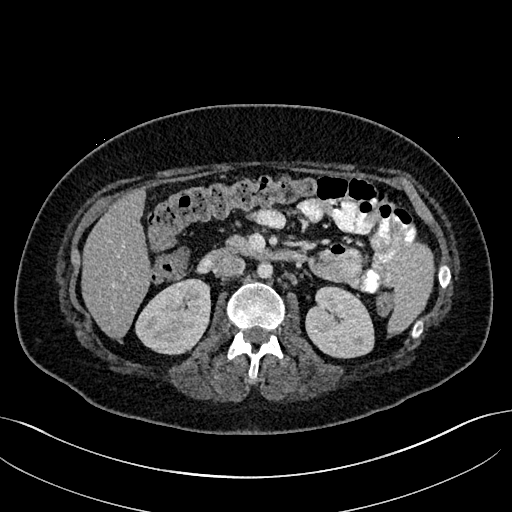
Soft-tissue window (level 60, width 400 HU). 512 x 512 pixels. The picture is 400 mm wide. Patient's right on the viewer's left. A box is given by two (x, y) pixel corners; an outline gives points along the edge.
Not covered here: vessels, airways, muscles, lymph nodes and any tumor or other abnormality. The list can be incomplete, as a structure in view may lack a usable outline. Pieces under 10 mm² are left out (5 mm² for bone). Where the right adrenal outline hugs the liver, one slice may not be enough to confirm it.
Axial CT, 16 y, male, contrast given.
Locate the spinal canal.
At (247, 327)-(264, 342).
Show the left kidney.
Outline (324, 286) (338, 287) (349, 292) (367, 311) (373, 327) (373, 346) (367, 353) (355, 357) (333, 356) (322, 351) (310, 338) (305, 327) (306, 314) (316, 305) (316, 292).
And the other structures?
Liver: outline (141, 190) (145, 194) (139, 222) (149, 261) (149, 285) (127, 331) (115, 339) (98, 325) (84, 301) (81, 285) (83, 252) (91, 231) (102, 216) (118, 202)
Spleen: outline (412, 244) (423, 244) (430, 251) (433, 262) (433, 280) (427, 300) (421, 311) (400, 332) (390, 334) (387, 325) (395, 306) (395, 286) (390, 263) (395, 256)
Pancreas: (225, 235)-(245, 246)
Duodenum: outline (244, 245) (252, 246) (261, 250) (293, 250) (305, 255) (307, 259) (305, 261) (291, 261) (284, 259) (263, 261) (237, 252) (222, 257) (207, 272) (197, 272) (196, 269) (199, 261) (212, 250) (225, 246) (239, 248)
Small intestine: (245, 209)-(286, 229); outline (321, 175) (364, 178) (385, 190) (391, 202) (402, 205) (412, 214) (417, 235) (389, 260) (391, 288) (382, 287) (375, 293) (365, 293) (346, 282) (321, 279) (310, 269) (309, 257) (333, 242) (357, 249) (362, 256) (363, 270) (370, 266) (374, 254) (364, 234) (342, 232) (327, 214) (314, 224) (296, 206) (317, 194) (316, 179)
Large intestine: outline (282, 173) (287, 173) (292, 179) (311, 177) (315, 193) (303, 195) (290, 204) (275, 202) (269, 209) (258, 205) (248, 211) (233, 208) (224, 220) (213, 215) (206, 222) (198, 220) (189, 224) (176, 235) (176, 246) (187, 245) (190, 250) (186, 273) (175, 281) (152, 282) (155, 255) (148, 240) (146, 215) (158, 203) (188, 188) (212, 183) (229, 185) (243, 178) (253, 182) (262, 174) (274, 180); (376, 291)-(394, 316)
Right kidney: outline (188, 279) (198, 279) (209, 289) (210, 311) (206, 327) (196, 343) (183, 353) (165, 354) (155, 351) (138, 337) (136, 322) (144, 308) (157, 294)
Bones: (227, 283)-(283, 329); outline (239, 332) (242, 333) (243, 340) (245, 342) (248, 342) (251, 346) (251, 352) (253, 354) (256, 354) (261, 346) (269, 341) (271, 336) (275, 336) (282, 356) (280, 358) (272, 353) (265, 353) (258, 360) (257, 372) (255, 376) (250, 376) (249, 370) (252, 359) (247, 353) (238, 354) (231, 359) (228, 357) (230, 347) (236, 334); (412, 319)-(424, 336); (439, 266)-(449, 287)
Skin surface: outline (223, 104) (296, 104) (354, 114) (405, 136) (445, 169) (477, 219) (489, 256) (493, 284) (493, 307) (487, 337) (477, 356) (466, 367) (434, 389) (350, 423) (285, 435) (210, 435) (103, 411) (31, 360) (18, 337) (14, 292) (28, 235) (52, 189) (87, 154) (126, 130) (175, 112)